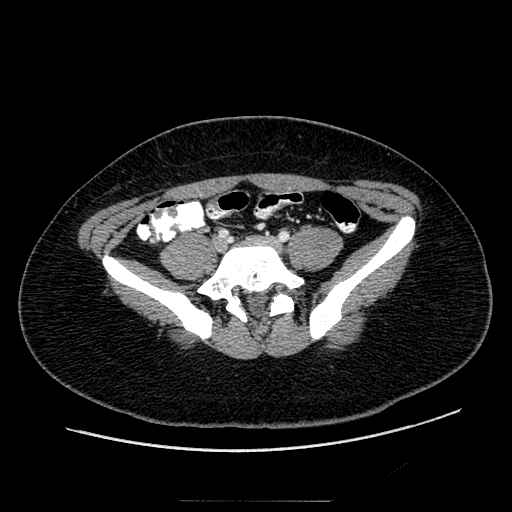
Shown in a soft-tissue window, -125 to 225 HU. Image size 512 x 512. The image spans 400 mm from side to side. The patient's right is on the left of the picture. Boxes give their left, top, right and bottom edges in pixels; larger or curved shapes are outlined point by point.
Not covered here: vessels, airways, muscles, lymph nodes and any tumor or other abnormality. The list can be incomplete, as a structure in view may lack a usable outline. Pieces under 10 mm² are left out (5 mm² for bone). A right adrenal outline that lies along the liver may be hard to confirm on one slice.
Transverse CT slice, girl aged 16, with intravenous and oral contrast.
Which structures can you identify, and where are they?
Small intestine: left=152, top=199, right=204, bottom=241
Large intestine: left=137, top=214, right=154, bottom=241; left=205, top=189, right=250, bottom=218; left=253, top=190, right=303, bottom=219; left=318, top=190, right=361, bottom=232
Bones: outline (105, 256) (116, 260) (134, 275) (153, 286) (183, 294) (193, 306) (205, 312) (210, 317) (212, 321) (211, 333) (207, 337) (202, 338) (187, 330) (177, 315) (167, 306) (142, 291) (112, 277) (103, 264); outline (257, 245) (273, 248) (283, 265) (303, 282) (291, 288) (283, 282) (275, 281) (261, 290) (248, 289) (239, 284) (233, 286) (230, 290) (231, 295) (239, 300) (238, 306) (246, 316) (246, 320) (243, 322) (226, 308) (228, 301) (224, 297) (213, 299) (200, 293) (198, 289) (215, 273) (230, 250); left=270, top=293, right=293, bottom=315; outline (405, 217) (411, 218) (414, 222) (414, 230) (410, 240) (399, 251) (354, 286) (341, 305) (341, 317) (336, 323) (318, 338) (312, 337) (310, 333) (310, 315) (314, 309) (326, 298) (334, 286) (353, 275) (381, 249) (402, 218)
Skin surface: outline (228, 116) (289, 116) (356, 132) (406, 156) (449, 193) (479, 239) (492, 293) (487, 332) (465, 365) (442, 383) (375, 415) (334, 425) (298, 429) (216, 429) (150, 423) (88, 401) (44, 370) (24, 339) (18, 296) (30, 254) (48, 224) (81, 186) (131, 148) (182, 124)